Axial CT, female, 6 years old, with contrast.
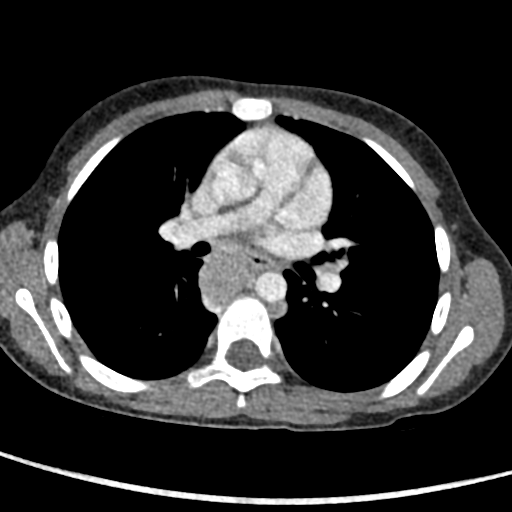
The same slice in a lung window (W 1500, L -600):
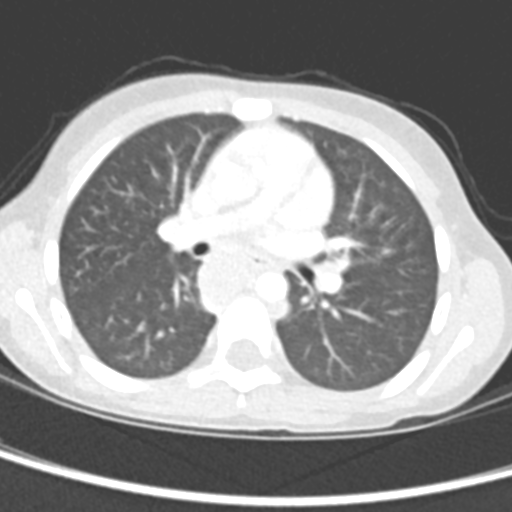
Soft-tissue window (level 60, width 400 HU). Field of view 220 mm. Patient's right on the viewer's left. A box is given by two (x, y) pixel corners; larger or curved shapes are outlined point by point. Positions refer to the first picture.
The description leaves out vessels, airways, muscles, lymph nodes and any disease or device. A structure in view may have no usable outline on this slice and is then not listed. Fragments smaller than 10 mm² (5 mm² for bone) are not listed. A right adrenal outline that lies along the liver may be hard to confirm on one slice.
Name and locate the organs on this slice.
Right lung at outline (195, 112) (229, 114) (242, 127) (214, 151) (193, 188) (190, 187) (190, 176) (185, 176) (183, 199) (178, 209) (166, 217) (156, 231) (174, 252) (190, 253) (201, 242) (208, 246) (206, 252) (194, 256) (201, 262) (195, 285) (199, 303) (215, 317) (215, 323) (199, 354) (186, 367) (164, 377) (133, 377) (101, 361) (75, 325) (60, 283) (60, 231) (66, 213) (82, 187) (121, 142) (150, 124); 54.5 cm². Heart at outline (266, 126) (286, 130) (303, 140) (323, 165) (331, 188) (331, 206) (321, 227) (311, 236) (284, 246) (254, 245) (229, 236) (213, 220) (205, 199) (206, 173) (216, 156) (241, 134); 22.2 cm². Esophagus at outline (224, 239) (230, 240) (252, 250) (265, 254) (274, 261) (274, 264) (266, 269) (255, 269) (239, 255) (224, 251) (221, 248) (221, 242); 1.4 cm². Spinal canal: outline (241, 340) (251, 342) (257, 348) (259, 355) (257, 363) (250, 369) (246, 370) (240, 370) (234, 367) (228, 359) (228, 350) (230, 346) (234, 342). Left lung at outline (284, 119) (317, 124) (350, 136) (371, 149) (412, 192) (433, 231) (437, 291) (427, 330) (413, 356) (392, 377) (371, 387) (340, 391) (312, 383) (292, 366) (276, 331) (276, 323) (290, 312) (290, 284) (285, 273) (292, 272) (309, 291) (308, 295) (301, 297) (303, 304) (307, 304) (316, 293) (336, 294) (344, 282) (342, 273) (352, 263) (351, 249) (362, 245) (347, 233) (332, 237) (326, 234) (325, 226) (334, 207) (332, 174) (314, 145) (285, 124) with a hole (322, 299) (338, 311) (338, 318) (319, 305); (315, 254)-(326, 262); 46.9 cm². Bones at outline (21, 288) (26, 289) (31, 294) (35, 310) (52, 338) (58, 353) (69, 368) (69, 371) (66, 371) (61, 367) (35, 320) (17, 303) (15, 299) (15, 294); (44, 241)-(57, 283); (50, 298)-(71, 337); outline (116, 138) (118, 139) (116, 143) (98, 162) (72, 197) (68, 199) (68, 192) (74, 180) (90, 158) (100, 148); outline (81, 356) (91, 358) (118, 374) (144, 384) (146, 387) (144, 389) (131, 392) (123, 392) (112, 389) (98, 381) (83, 366) (80, 359); outline (243, 298) (255, 299) (264, 307) (272, 334) (269, 343) (270, 352) (264, 356) (251, 339) (241, 337) (229, 344) (224, 359) (229, 365) (242, 372) (265, 366) (278, 376) (279, 381) (261, 383) (246, 391) (240, 391) (225, 380) (217, 378) (196, 387) (192, 386) (188, 376) (210, 366) (216, 357) (217, 332) (221, 317) (234, 301); outline (242, 99) (266, 100) (270, 104) (270, 113) (259, 119) (244, 119) (238, 116) (233, 111) (235, 103); outline (365, 139) (371, 140) (376, 143) (393, 157) (408, 174) (413, 183) (413, 186) (410, 186) (366, 142); outline (425, 351) (429, 354) (429, 356) (426, 364) (417, 376) (406, 387) (396, 394) (386, 397) (383, 396) (382, 394) (387, 385) (418, 355); outline (466, 326) (469, 326) (473, 330) (473, 338) (470, 343) (458, 351) (445, 364) (429, 387) (423, 393) (419, 394) (417, 391) (418, 389) (442, 361) (450, 350) (459, 333); (432, 293)-(450, 333); (435, 227)-(450, 270). Skin surface: outline (178, 75) (216, 76) (338, 90) (382, 104) (419, 127) (444, 155) (477, 219) (510, 255) (510, 356) (471, 395) (446, 410) (370, 429) (305, 432) (196, 427) (104, 411) (50, 391) (2, 355) (1, 206) (31, 183) (65, 130) (92, 105) (128, 86).